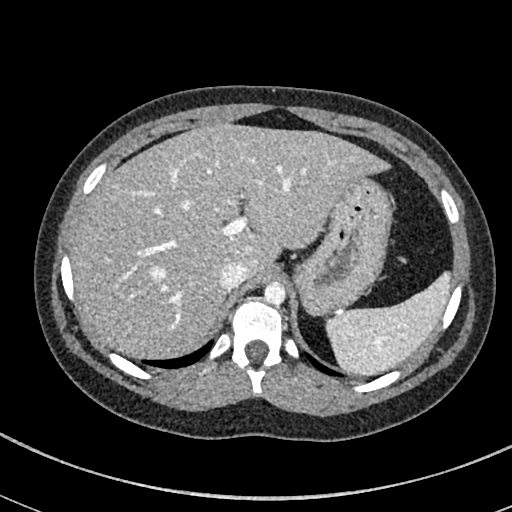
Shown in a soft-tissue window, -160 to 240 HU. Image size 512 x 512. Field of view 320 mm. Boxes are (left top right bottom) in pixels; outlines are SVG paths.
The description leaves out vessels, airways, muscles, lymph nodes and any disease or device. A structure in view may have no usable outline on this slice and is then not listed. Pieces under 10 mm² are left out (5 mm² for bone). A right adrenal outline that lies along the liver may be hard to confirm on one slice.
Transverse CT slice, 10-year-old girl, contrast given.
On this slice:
- Vertebral canal: (244 340 269 362)
- Right lung: outline M205 346H207L206 351L192 363H188L180 367H163L154 363L155 361L175 360L177 358H183L185 356L193 354Z
- Left lung: (316 364 326 370)
- Liver: outline M212 124L319 131L355 144L391 167L351 181L336 198L323 227L311 243L300 249H283L272 264L233 289L208 334L193 349L165 359L126 355L98 339L80 315L71 265V247L78 221L92 193L117 167L177 134Z
- Spleen: outline M448 269L450 288L445 309L431 333L407 358L375 374L350 373L338 365L325 330V324L332 316L349 310L389 307L404 302Z
- Stomach: outline M363 179L381 185L393 205L383 265L370 287L354 301L326 315H309L300 301L293 270L321 244L345 190Z
- Bone: (61 257 72 298); outline M102 165H104L105 168L101 177L94 187L89 192L86 193L84 191V184L86 180L96 168Z; outline M111 354H115L132 363L148 374L149 377L141 378L125 372L112 361L110 357Z; (210 335 229 357); (232 302 281 367); (247 370 264 392); (286 340 297 356); outline M391 372H398L399 375L391 383L381 388L360 392L355 389L357 386L372 382Z; outline M442 191L446 192L455 204L458 218L454 222L450 220L444 207L442 201Z; outline M458 287L460 289V298L457 309L449 324L444 327L443 317L447 305L452 294Z
- Body surface (skin): outline M229 85L329 90L383 104L425 129L446 150L471 186L485 216L493 246V312L485 339L467 371L441 400L423 413L382 431L340 441H297L258 435L225 439L186 437L134 423L107 410L76 385L54 357L36 309L34 256L44 212L60 178L93 138L134 108L183 90Z